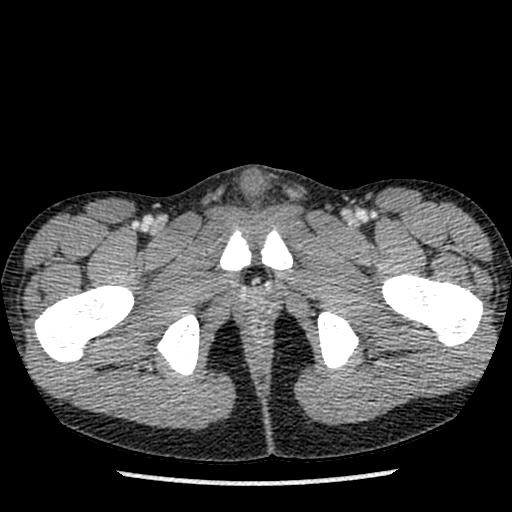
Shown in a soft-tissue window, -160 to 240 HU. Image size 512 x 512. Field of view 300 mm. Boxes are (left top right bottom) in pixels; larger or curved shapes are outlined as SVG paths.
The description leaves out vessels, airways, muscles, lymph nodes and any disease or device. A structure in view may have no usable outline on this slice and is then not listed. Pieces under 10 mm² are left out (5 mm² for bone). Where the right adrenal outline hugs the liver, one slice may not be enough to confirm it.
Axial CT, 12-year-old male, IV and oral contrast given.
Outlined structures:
Right proximal femur at outline M104 286H117L127 290L133 298L130 311L115 325L91 338L77 359H54L37 337L34 327L36 320L57 302Z; about 15.6 cm² on this slice. Prostate at (242 288 270 314); about 2.2 cm² on this slice. Rectum: (244 319 271 354); about 3.0 cm² on this slice. Left proximal femur: outline M403 274L461 286L479 299L483 307L482 313L471 336L458 345L443 344L434 329L392 307L384 298L383 286L389 279Z; about 15.2 cm² on this slice. Other bones at (158 316 199 375); (220 232 251 270); (261 231 291 269); (318 312 357 367). Outer skin contour: outline M250 164L289 170L335 188H353L397 178L435 182L467 196L493 222L510 247V298L481 376L456 414L442 427L391 449L347 459L314 462L266 459L241 465H200L144 457L86 439L69 429L46 402L20 355L1 298V267L28 224L49 206L79 194L114 190L166 196L218 172Z.